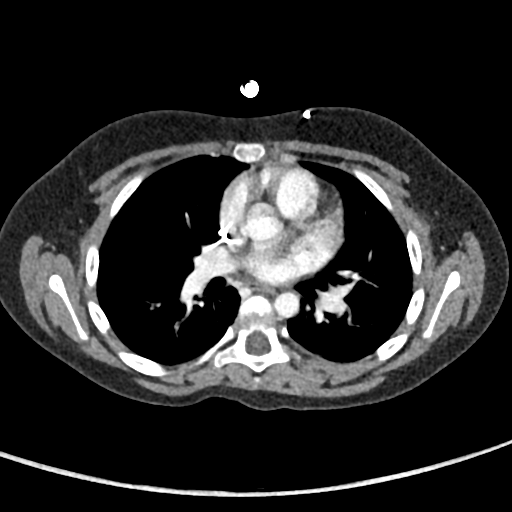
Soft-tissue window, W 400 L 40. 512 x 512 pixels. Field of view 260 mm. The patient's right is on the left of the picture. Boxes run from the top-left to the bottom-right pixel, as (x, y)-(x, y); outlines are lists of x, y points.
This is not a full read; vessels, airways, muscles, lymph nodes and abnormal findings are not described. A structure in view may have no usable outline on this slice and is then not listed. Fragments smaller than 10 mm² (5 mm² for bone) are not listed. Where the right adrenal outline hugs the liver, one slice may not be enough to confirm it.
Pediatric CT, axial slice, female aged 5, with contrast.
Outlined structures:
| Label | Position |
|---|---|
| Right lung | outline (202, 155) (213, 158) (227, 156) (245, 166) (224, 188) (219, 201) (217, 238) (202, 244) (192, 257) (193, 268) (183, 281) (178, 299) (188, 315) (195, 306) (204, 305) (204, 292) (210, 281) (222, 278) (236, 290) (239, 305) (233, 321) (210, 347) (184, 361) (161, 363) (127, 346) (114, 331) (100, 305) (97, 292) (100, 248) (116, 215) (147, 178) (176, 162) |
| Heart | outline (272, 162) (293, 164) (334, 186) (341, 200) (344, 233) (342, 243) (322, 268) (279, 283) (262, 281) (247, 273) (224, 245) (220, 226) (222, 198) (229, 184) (245, 171) |
| Vertebral canal | (246, 333)-(268, 355) |
| Esophagus | (248, 282)-(280, 293) |
| Left lung | outline (311, 163) (337, 168) (357, 179) (391, 215) (403, 235) (409, 257) (411, 296) (401, 321) (371, 353) (353, 361) (334, 361) (310, 351) (288, 331) (288, 321) (302, 310) (310, 312) (317, 324) (326, 321) (327, 314) (341, 316) (349, 309) (346, 296) (361, 278) (356, 271) (343, 269) (337, 273) (350, 281) (330, 285) (323, 290) (316, 289) (313, 293) (305, 288) (307, 282) (328, 267) (345, 241) (344, 205) (340, 193) (333, 184) (308, 168) |
| Bone | outline (54, 274) (58, 275) (61, 278) (67, 298) (80, 327) (87, 337) (86, 339) (82, 339) (80, 337) (72, 318) (72, 315) (61, 296) (49, 286) (49, 279); (86, 247)-(98, 285); (88, 302)-(108, 332); outline (138, 177) (140, 178) (140, 181) (137, 186) (121, 204) (117, 211) (113, 215) (111, 215) (110, 212) (114, 200) (129, 182); outline (121, 352) (134, 354) (150, 360) (157, 364) (164, 373) (161, 375) (150, 375) (138, 371) (128, 365) (120, 357) (119, 354); outline (230, 327) (232, 329) (233, 335) (221, 344) (206, 359) (200, 361) (202, 357) (222, 339); outline (253, 324) (262, 324) (267, 329) (273, 328) (275, 330) (277, 340) (288, 359) (285, 362) (272, 363) (260, 371) (256, 371) (240, 362) (228, 362) (216, 366) (214, 363) (216, 355) (233, 346) (238, 339) (239, 332) (243, 329) (248, 330) with a hole (255, 329) (261, 330) (268, 337) (271, 349) (267, 354) (255, 356) (248, 354) (245, 351) (245, 338); (234, 144)-(263, 161); (240, 296)-(270, 315); outline (357, 171) (368, 176) (383, 190) (389, 200) (391, 206) (390, 208) (386, 206) (356, 175); outline (403, 334) (406, 335) (406, 338) (400, 348) (389, 357) (382, 360) (380, 359) (377, 352) (378, 349) (388, 340); (407, 231)-(421, 273); (407, 289)-(423, 323); outline (453, 271) (456, 271) (459, 274) (459, 284) (447, 295) (434, 322) (431, 334) (428, 337) (425, 337) (424, 333) (430, 324) (436, 306) (444, 290) (447, 279) |
| Body surface (skin) | outline (322, 106) (373, 112) (413, 134) (476, 192) (510, 252) (510, 289) (491, 323) (466, 351) (422, 384) (391, 399) (340, 409) (257, 409) (223, 399) (179, 406) (145, 403) (114, 393) (83, 376) (37, 344) (1, 309) (1, 219) (33, 182) (98, 129) (120, 118) (150, 110) (259, 116) |